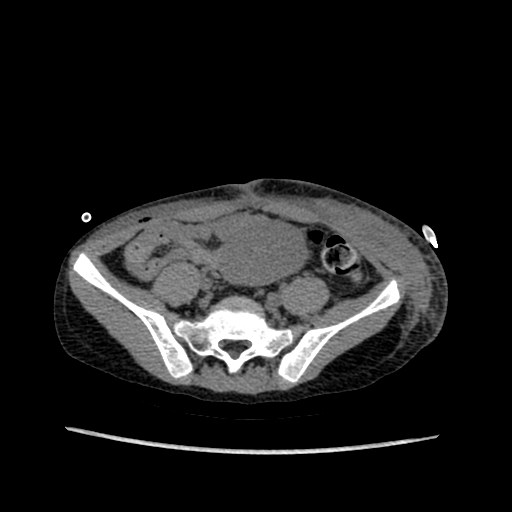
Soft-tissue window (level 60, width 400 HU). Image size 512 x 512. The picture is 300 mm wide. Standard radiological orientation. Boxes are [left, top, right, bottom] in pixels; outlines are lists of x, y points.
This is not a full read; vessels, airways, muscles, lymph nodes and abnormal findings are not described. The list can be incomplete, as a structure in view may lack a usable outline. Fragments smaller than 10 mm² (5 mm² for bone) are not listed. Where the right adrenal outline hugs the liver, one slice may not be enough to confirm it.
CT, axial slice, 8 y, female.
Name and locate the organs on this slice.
| Organ or tissue | Where |
|---|---|
| Small intestine | outline 236,212 257,212 295,225 309,251 306,263 281,279 251,286 234,285 213,267 183,258 168,263 150,281 138,279 124,266 124,247 152,224 163,221 202,224 |
| Large intestine | outline 309,227 316,227 335,232 342,235 352,244 361,258 365,271 365,280 362,285 355,285 346,275 334,274 327,270 319,257 322,248 319,245 312,244 305,237 305,231 |
| Bones | outline 80,254 85,255 109,285 124,298 139,307 158,313 163,317 174,339 185,352 191,365 189,372 185,375 175,377 169,371 150,331 143,321 121,301 89,282 74,269 74,264; outline 220,310 255,314 270,329 289,330 291,341 272,356 254,355 245,360 235,371 230,371 222,358 216,354 201,355 192,350 175,331 176,324 181,321 191,324 203,322 212,313 with a hole 223,338 248,339 252,345 237,359 232,359 218,347 217,343; outline 392,280 394,280 397,285 399,294 397,301 364,315 339,329 320,348 295,381 284,378 278,372 284,356 296,347 307,332 313,329 334,326 360,313 380,295 |
| Skin surface | outline 262,178 303,180 338,190 388,212 425,237 439,257 447,283 447,310 435,338 404,365 365,387 296,401 253,405 204,401 124,381 75,359 62,346 54,324 54,289 66,254 83,234 113,216 154,200 |